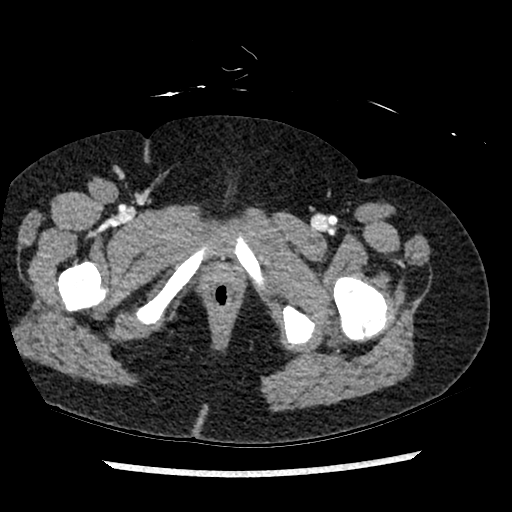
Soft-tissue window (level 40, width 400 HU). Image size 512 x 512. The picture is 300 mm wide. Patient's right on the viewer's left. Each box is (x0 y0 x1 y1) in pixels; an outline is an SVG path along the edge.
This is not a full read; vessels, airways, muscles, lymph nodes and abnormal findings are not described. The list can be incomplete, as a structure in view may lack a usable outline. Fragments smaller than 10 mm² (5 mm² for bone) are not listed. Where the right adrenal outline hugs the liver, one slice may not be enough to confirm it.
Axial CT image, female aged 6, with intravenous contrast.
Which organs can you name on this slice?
Rectum, right proximal femur and left proximal femur.
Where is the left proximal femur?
Outline M345 276L355 278L376 290L383 298L387 307V318L384 325L374 334L364 339L353 340L349 338L342 327V319L334 298V286L338 279Z.
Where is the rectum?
At (213 284 229 306).
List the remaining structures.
- Right proximal femur: (58 262 105 309)
- Other bones: outline M202 249H204L202 259L196 270L168 302L159 318L150 323H144L140 320L137 316L139 309L151 301L163 289L178 267L196 252Z; outline M240 237L257 260L260 269V275L262 278L260 283H258L240 263L235 253L237 240Z; (283 306 314 344)
- Skin surface: outline M205 115L262 118L299 128L331 145L364 174L396 175L411 180L433 193L452 211L481 259L489 293V321L479 351L448 390L378 423L291 443H216L183 437H158L74 415L51 404L43 396L20 354L1 297V213L14 180L42 156L75 140L115 130L150 132L173 120Z